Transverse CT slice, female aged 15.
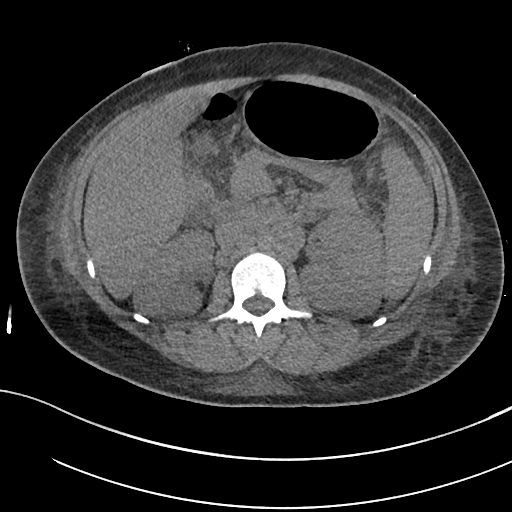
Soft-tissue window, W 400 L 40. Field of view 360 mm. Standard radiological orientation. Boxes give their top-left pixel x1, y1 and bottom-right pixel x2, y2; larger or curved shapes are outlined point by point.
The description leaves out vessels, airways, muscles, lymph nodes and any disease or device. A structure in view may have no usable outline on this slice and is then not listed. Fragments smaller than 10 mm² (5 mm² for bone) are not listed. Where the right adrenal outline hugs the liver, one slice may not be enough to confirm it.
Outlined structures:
Vertebral canal: x1=243 y1=295 x2=273 y2=315. Liver: outline [202, 93, 209, 96, 208, 100, 179, 132, 187, 186, 183, 219, 144, 266, 129, 294, 115, 298, 100, 277, 84, 231, 84, 204, 94, 168, 107, 143, 129, 123, 163, 104]; area 71.4 cm². Gallbladder at x1=196 y1=131 x2=212 y2=158; area 1.9 cm². The spleen is at outline [392, 140, 402, 147, 419, 172, 432, 206, 430, 235, 422, 264, 409, 290, 395, 300, 385, 296, 388, 261, 385, 223, 390, 198, 383, 170, 383, 154, 386, 145]; area 27.7 cm². Stomach: outline [278, 79, 320, 86, 366, 101, 376, 109, 382, 121, 378, 140, 364, 154, 343, 161, 288, 157, 266, 148, 247, 129, 244, 107, 259, 85]; area 43.7 cm². Duodenum: x1=195 y1=197 x2=246 y2=222; area 4.6 cm². Small bowel at outline [256, 149, 298, 161, 348, 166, 352, 171, 352, 184, 360, 210, 334, 210, 313, 223, 302, 223, 296, 215, 300, 197, 304, 193, 317, 192, 321, 187, 294, 169, 276, 165, 266, 167, 276, 193, 247, 204, 232, 200, 229, 197, 229, 184, 234, 164, 240, 156]; area 25.0 cm². Large bowel: outline [188, 168, 195, 168, 199, 170, 207, 178, 215, 190, 215, 192, 212, 195, 201, 198, 194, 205, 194, 214, 199, 220, 199, 222, 195, 225, 187, 225, 184, 223, 189, 201, 189, 184, 187, 170]; x1=201 y1=91 x2=238 y2=122; x1=365 y1=152 x2=383 y2=184; area 11.1 cm². Right kidney at outline [193, 228, 207, 230, 214, 242, 213, 276, 205, 288, 201, 307, 193, 315, 182, 318, 149, 317, 137, 312, 133, 294, 144, 270, 170, 241]; area 26.6 cm². The left kidney is at outline [331, 213, 363, 216, 372, 221, 383, 236, 385, 271, 381, 301, 374, 313, 362, 319, 347, 319, 317, 309, 309, 303, 301, 288, 300, 275, 309, 262, 308, 246, 317, 239, 318, 224]; area 36.4 cm². Bone at x1=88 y1=261 x2=94 y2=276; x1=134 y1=314 x2=147 y2=322; outline [256, 253, 269, 256, 281, 266, 285, 279, 281, 295, 284, 305, 290, 310, 299, 312, 304, 310, 310, 314, 308, 317, 288, 316, 282, 317, 278, 322, 266, 322, 259, 335, 251, 321, 239, 323, 234, 317, 229, 316, 212, 319, 226, 313, 232, 307, 234, 304, 232, 273, 243, 259] with a hole [255, 287, 258, 287, 265, 296, 275, 302, 275, 305, 267, 313, 259, 317, 252, 315, 241, 306, 242, 302, 254, 293]; x1=374 y1=318 x2=385 y2=325; x1=424 y1=257 x2=430 y2=272. Body surface (skin) at outline [262, 42, 299, 42, 320, 46, 362, 60, 384, 72, 414, 94, 439, 119, 463, 151, 483, 187, 503, 248, 503, 287, 497, 311, 479, 344, 460, 365, 414, 393, 373, 403, 337, 407, 216, 407, 159, 395, 73, 355, 50, 334, 26, 294, 16, 251, 16, 222, 26, 185, 50, 147, 93, 106, 132, 80, 149, 76, 199, 52].